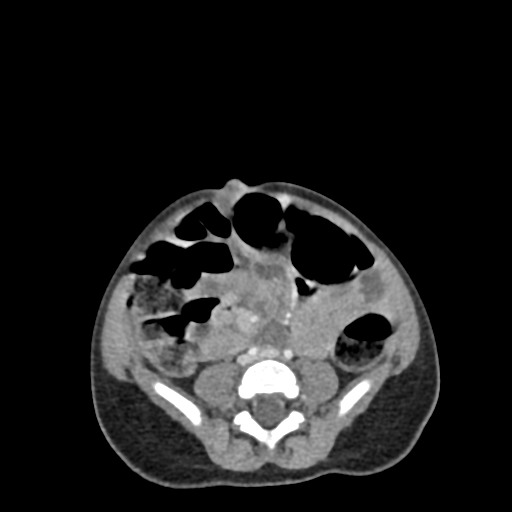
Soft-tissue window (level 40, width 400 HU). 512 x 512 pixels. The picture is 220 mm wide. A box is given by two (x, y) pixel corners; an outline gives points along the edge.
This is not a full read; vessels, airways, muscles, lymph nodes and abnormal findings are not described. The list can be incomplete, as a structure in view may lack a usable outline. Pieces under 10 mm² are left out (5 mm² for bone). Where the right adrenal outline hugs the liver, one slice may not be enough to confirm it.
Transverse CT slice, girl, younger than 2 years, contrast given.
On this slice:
Small intestine: outline (233, 192) (239, 192) (229, 212) (235, 239) (251, 252) (285, 260) (314, 286) (332, 289) (348, 284) (360, 275) (351, 231) (357, 234) (383, 271) (399, 312) (397, 329) (392, 329) (390, 320) (380, 311) (367, 310) (353, 316) (335, 332) (328, 354) (323, 359) (297, 357) (284, 346) (255, 344) (239, 354) (203, 363) (188, 336) (187, 322) (181, 314) (186, 297) (171, 283) (170, 267) (162, 260) (141, 252) (161, 230) (194, 204) (211, 196)
Large intestine: outline (138, 256) (165, 264) (169, 269) (170, 284) (184, 297) (179, 313) (199, 360) (197, 369) (188, 377) (172, 378) (163, 374) (144, 357) (136, 343) (126, 307) (125, 274) (128, 264); outline (252, 190) (271, 194) (288, 204) (324, 216) (347, 231) (355, 253) (357, 276) (337, 286) (319, 286) (304, 278) (286, 259) (243, 245) (232, 228) (231, 213) (236, 199); outline (366, 312) (378, 312) (389, 322) (390, 337) (388, 345) (381, 358) (370, 368) (359, 372) (345, 371) (338, 367) (332, 359) (332, 342) (338, 331) (346, 323)
Skeleton: outline (157, 383) (166, 386) (191, 402) (199, 411) (199, 423) (195, 424) (192, 422) (180, 409) (159, 394) (154, 387); outline (243, 411) (246, 411) (251, 418) (263, 430) (268, 433) (275, 429) (294, 411) (300, 413) (303, 417) (303, 420) (298, 424) (298, 426) (295, 429) (285, 433) (274, 443) (272, 447) (270, 447) (265, 441) (262, 441) (255, 436) (240, 429) (240, 425) (234, 422) (235, 417); (238, 360)-(298, 398); (340, 381)-(369, 414)
Outer skin contour: outline (232, 182) (249, 186) (291, 184) (328, 198) (354, 216) (384, 244) (413, 281) (435, 338) (439, 391) (431, 416) (417, 442) (394, 465) (369, 475) (327, 475) (287, 485) (178, 489) (153, 483) (135, 473) (106, 440) (96, 417) (90, 387) (92, 328) (106, 287) (144, 227) (162, 208) (181, 196)